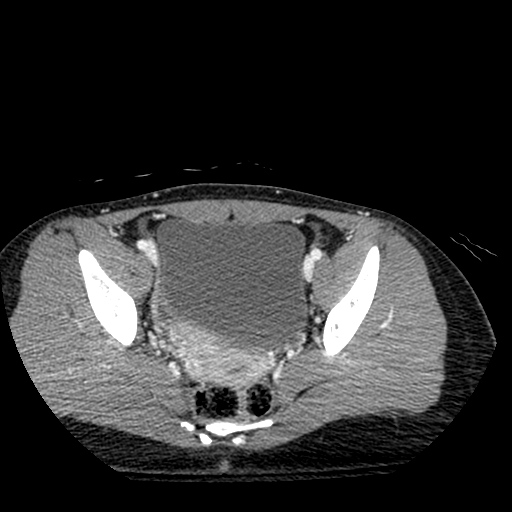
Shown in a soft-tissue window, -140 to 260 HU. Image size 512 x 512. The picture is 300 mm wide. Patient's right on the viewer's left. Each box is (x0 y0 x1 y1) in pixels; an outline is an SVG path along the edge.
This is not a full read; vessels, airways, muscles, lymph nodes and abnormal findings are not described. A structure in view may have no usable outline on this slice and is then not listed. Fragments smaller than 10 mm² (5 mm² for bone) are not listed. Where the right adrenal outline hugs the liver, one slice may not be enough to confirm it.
Axial CT image, 13 y, girl, with intravenous contrast.
Outlined structures:
[{"structure": "small intestine", "location": ["(136 217 154 238)"]},
{"structure": "large intestine", "location": ["(316 236 330 247)"]},
{"structure": "urinary bladder", "location": ["outline M168 219L228 227L281 223L301 232L305 238L301 259L302 287L307 305L304 328L273 351H261L236 347L188 319L165 323L160 317L163 265L157 228Z"]},
{"structure": "rectum", "location": ["outline M192 379L202 382H219L237 391H241L253 382H264L273 390L274 398L271 410L266 416L257 419L239 417L196 419L192 415L188 398L189 383Z"]},
{"structure": "uterus and cervix", "location": ["outline M181 321L195 324L236 349L270 354L275 359V365L264 376L252 380L241 389L218 380L192 377L184 369V351L170 335L171 326Z"]},
{"structure": "bones", "location": ["outline M83 249L93 255L107 276L134 301L137 317L136 333L128 345H124L112 337L93 312L78 261V255Z", "(181 422 193 430)", "(199 433 211 444)", "outline M267 419H270L272 422L268 426L233 431L225 435H219L206 429V426L208 424L214 422H229L238 425H245L260 422Z", "(233 437 242 444)", "outline M373 246L378 249L379 267L376 289L370 307L351 339L336 354L333 356L328 355L323 344V331L328 314L352 286L367 253Z"]},
{"structure": "skin surface", "location": ["outline M194 183L280 186L376 208L414 226L453 261L475 291L489 319L495 346L467 400L428 445L396 469L380 475L301 481H137L105 463L66 428L40 394L16 346L1 289V249L29 224L62 208L113 201Z"]}]